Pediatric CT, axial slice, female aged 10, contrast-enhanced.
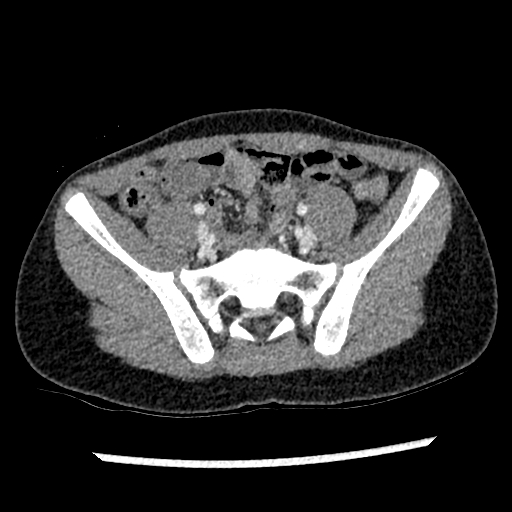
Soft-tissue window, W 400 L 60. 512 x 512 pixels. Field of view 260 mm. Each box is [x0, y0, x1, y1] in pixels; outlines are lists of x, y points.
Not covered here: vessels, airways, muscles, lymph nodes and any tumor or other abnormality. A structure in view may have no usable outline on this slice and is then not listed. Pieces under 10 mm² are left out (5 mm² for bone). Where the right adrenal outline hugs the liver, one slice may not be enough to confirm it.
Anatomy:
- Large bowel: [119, 167, 161, 217]; [350, 172, 388, 204]
- Small bowel: outline 235,146 263,148 285,155 317,148 337,149 358,155 367,168 355,180 349,181 334,173 327,183 315,182 302,187 297,193 290,220 276,234 268,226 271,194 266,190 257,191 261,196 259,221 252,225 247,225 244,219 246,201 243,194 229,185 216,185 192,197 163,196 161,169 166,160 194,158; outline 208,196 213,196 220,200 220,220 222,225 227,230 236,233 249,229 258,229 261,233 259,240 253,245 236,250 226,250 217,247 216,244 218,239 207,225 207,209 205,200
- Bone: outline 78,192 84,195 114,240 140,265 152,271 173,273 174,284 196,315 213,349 213,355 208,361 196,363 188,357 156,294 135,271 93,238 65,209 68,200; outline 260,248 271,248 315,265 333,262 336,265 335,279 312,307 313,316 309,323 304,321 305,305 297,293 281,291 270,310 255,317 244,316 240,299 230,294 217,305 221,329 214,331 193,295 181,282 180,272 183,268 197,270 209,267 244,249; [229, 319, 253, 340]; [269, 316, 294, 338]; outline 420,168 431,172 437,178 438,186 412,222 368,270 356,294 343,343 334,354 324,355 314,347 316,329 322,312 343,274 343,267 366,255 387,235 401,213
- Body surface (skin): outline 255,108 307,112 370,133 402,139 426,149 451,171 481,226 495,273 497,315 493,333 483,352 453,375 406,395 322,407 252,406 204,416 147,413 64,389 41,376 29,364 18,342 15,293 28,245 60,184 82,166 183,120 209,113